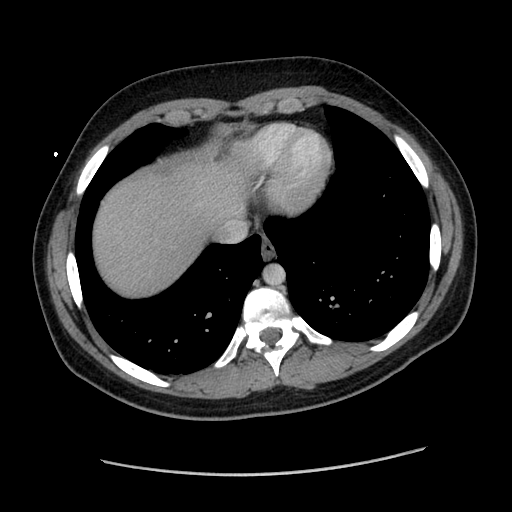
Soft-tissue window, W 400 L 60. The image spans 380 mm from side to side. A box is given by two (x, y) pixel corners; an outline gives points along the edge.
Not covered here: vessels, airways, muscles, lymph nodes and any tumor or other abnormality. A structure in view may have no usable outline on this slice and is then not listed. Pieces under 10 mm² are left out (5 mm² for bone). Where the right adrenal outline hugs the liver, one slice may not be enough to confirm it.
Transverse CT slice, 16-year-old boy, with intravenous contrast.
Structures:
[{"structure": "right lung", "location": ["outline (149, 124) (161, 124) (180, 133) (169, 137) (149, 161) (113, 183) (97, 204) (89, 241) (93, 267) (104, 286) (124, 300) (147, 300) (173, 286) (214, 244) (237, 244) (246, 251) (259, 249) (259, 272) (243, 298) (229, 342) (217, 358) (188, 373) (160, 373) (151, 367) (143, 367) (118, 352) (99, 333) (84, 301) (76, 260) (76, 226) (86, 189) (108, 155) (131, 134) with a hole (207, 311) (210, 311) (212, 316) (204, 320) (203, 317)"], "area": "93.8 cm²"},
{"structure": "liver", "location": ["outline (198, 147) (214, 148) (227, 154) (243, 170) (247, 179) (244, 210) (247, 230) (244, 237) (234, 243) (209, 239) (170, 285) (151, 295) (129, 297) (117, 292) (102, 275) (93, 250) (94, 223) (104, 197) (134, 172)"], "area": "89.4 cm²"},
{"structure": "heart", "location": ["outline (273, 122) (313, 128) (325, 138) (331, 151) (329, 171) (321, 190) (305, 209) (296, 213) (268, 210) (240, 159) (251, 138)"], "area": "34.3 cm²"},
{"structure": "esophagus", "location": ["(261, 243)-(274, 256)"]},
{"structure": "spinal canal", "location": ["outline (268, 329) (274, 329) (278, 332) (278, 339) (275, 343) (269, 344) (262, 339) (262, 334)"]},
{"structure": "left lung", "location": ["outline (328, 106) (358, 116) (387, 138) (419, 183) (429, 216) (427, 279) (421, 294) (392, 327) (380, 335) (359, 341) (336, 339) (321, 333) (295, 309) (290, 300) (286, 270) (264, 230) (265, 222) (271, 218) (285, 222) (296, 220) (314, 207) (336, 173) (332, 125) (324, 111) with a hole (331, 295) (341, 306) (333, 311) (327, 306)"], "area": "131.0 cm²"},
{"structure": "bones", "location": ["outline (70, 254) (75, 259) (79, 278) (79, 286) (81, 291) (81, 299) (79, 305) (75, 302) (73, 298) (67, 279) (66, 262)", "outline (105, 146) (107, 148) (105, 156) (87, 185) (79, 193) (77, 191) (77, 186) (83, 169) (97, 151)", "outline (113, 356) (127, 360) (150, 372) (163, 382) (167, 383) (167, 385) (157, 386) (130, 375) (121, 369) (114, 362) (112, 358)", "outline (261, 288) (277, 291) (284, 300) (279, 304) (279, 307) (263, 308) (258, 315) (249, 320) (251, 322) (259, 322) (260, 318) (267, 314) (275, 321) (291, 320) (294, 317) (299, 317) (312, 330) (329, 338) (330, 342) (311, 341) (301, 330) (292, 326) (291, 330) (298, 335) (281, 358) (276, 375) (264, 355) (266, 352) (282, 348) (281, 345) (276, 345) (276, 343) (282, 337) (283, 331) (280, 327) (268, 326) (259, 332) (258, 337) (265, 344) (259, 351) (254, 347) (246, 346) (249, 337) (246, 334) (237, 346) (235, 355) (224, 365) (217, 366) (217, 361) (228, 348) (237, 329) (245, 328) (247, 322) (243, 317) (243, 312) (248, 295)", "outline (413, 313) (417, 314) (416, 319) (409, 331) (403, 337) (383, 350) (376, 351) (371, 348) (381, 343) (403, 319)", "outline (396, 137) (401, 138) (412, 149) (423, 164) (428, 179) (427, 185) (424, 185) (414, 173) (402, 154) (396, 141)", "outline (434, 225) (439, 230) (441, 241) (440, 259) (436, 268) (434, 268) (430, 262) (430, 233)"]},
{"structure": "skin surface", "location": ["outline (288, 56) (326, 58) (366, 74) (409, 110) (452, 159) (469, 192) (477, 231) (475, 276) (465, 316) (448, 338) (384, 381) (346, 399) (313, 409) (229, 421) (195, 421) (157, 415) (111, 397) (72, 372) (60, 357) (46, 325) (34, 281) (32, 250) (38, 219) (70, 151) (100, 106) (137, 80) (187, 66)"]}]